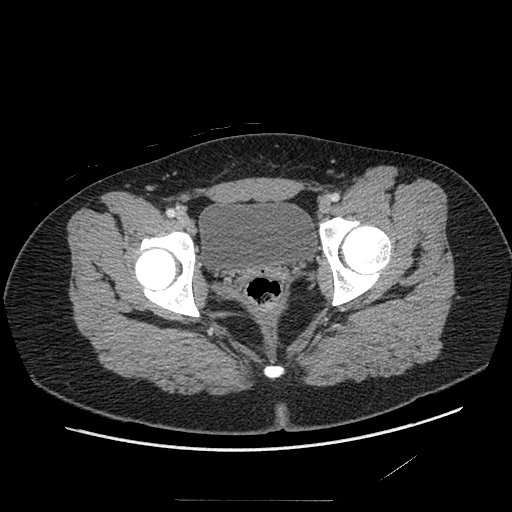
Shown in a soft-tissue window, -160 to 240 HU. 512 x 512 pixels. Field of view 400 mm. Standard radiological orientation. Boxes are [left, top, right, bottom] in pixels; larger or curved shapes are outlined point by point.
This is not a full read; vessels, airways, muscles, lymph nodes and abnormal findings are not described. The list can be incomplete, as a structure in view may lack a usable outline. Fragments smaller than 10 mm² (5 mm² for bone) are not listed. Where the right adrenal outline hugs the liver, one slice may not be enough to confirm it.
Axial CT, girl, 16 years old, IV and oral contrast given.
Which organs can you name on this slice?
Urinary bladder, rectum, right femoral head and left femoral head.
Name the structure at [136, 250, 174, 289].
Right femoral head.
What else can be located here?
- Urinary bladder: outline 218,203 288,203 299,207 309,216 315,229 314,254 304,261 209,269 202,255 199,216 206,207
- Rectum: [244, 276, 283, 324]
- Left femoral head: [343, 227, 390, 273]
- Other bones: outline 174,231 187,234 193,244 194,270 192,273 191,288 194,303 199,314 197,316 181,314 166,309 151,301 144,294 146,288 153,290 161,288 164,290 168,289 183,272 181,261 169,249 161,246 158,248 152,246 141,249 141,243 145,238 162,237; [264, 366, 283, 377]; outline 336,217 359,222 354,229 349,230 343,236 338,245 337,256 341,264 345,268 360,275 375,272 378,278 369,288 356,297 334,305 332,303 334,291 333,274 323,250 319,230 322,223
- Skin surface: outline 262,132 301,134 426,158 450,168 477,191 511,248 509,296 497,338 484,367 446,389 361,423 311,433 282,430 255,437 207,437 153,429 87,411 40,388 18,349 4,302 4,289 12,266 35,228 66,200 107,176 214,138